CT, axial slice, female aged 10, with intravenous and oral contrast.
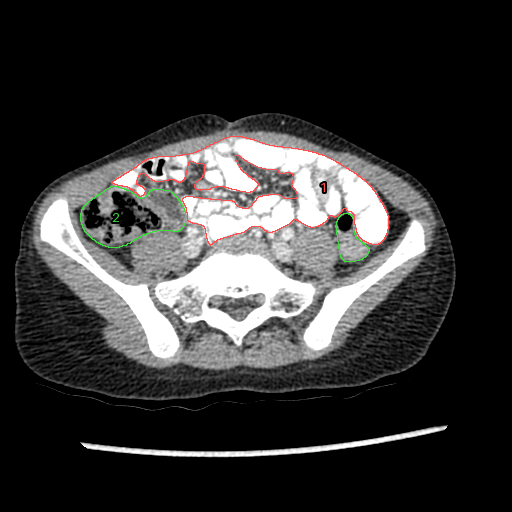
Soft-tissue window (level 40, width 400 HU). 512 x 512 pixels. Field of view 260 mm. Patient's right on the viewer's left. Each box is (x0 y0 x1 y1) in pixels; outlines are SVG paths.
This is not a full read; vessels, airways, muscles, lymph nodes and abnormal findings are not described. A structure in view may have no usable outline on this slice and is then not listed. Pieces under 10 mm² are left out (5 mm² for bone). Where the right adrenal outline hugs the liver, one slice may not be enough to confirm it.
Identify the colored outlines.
1: small intestine
2: large intestine
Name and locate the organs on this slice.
- Small intestine: outline M229 136L316 152L353 171L372 187L387 212L388 229L384 239L378 244L362 240L356 232L354 215L344 208L337 216L330 215L315 227L295 219L272 232L252 226L210 245L204 227L187 220L183 197L232 200L247 208L262 195L297 196L291 185V173L257 167L238 155L235 159L240 168L258 183L253 191L223 186L196 189L194 184L204 173V165L192 161L180 182L173 179L154 181L141 173L136 181L145 189L141 196L126 186L112 183L148 158L192 153Z; 37.5 cm²
- Large intestine: outline M110 186L124 188L141 198L152 189L171 191L185 211L183 227L178 231H153L119 247H108L96 242L82 227L81 209L89 200Z; (335 213 369 261); 14.8 cm²
- Bones: outline M60 199L67 203L71 225L92 259L118 281L132 288L140 286L146 288L155 308L170 323L178 339L179 344L172 355L169 357L155 355L149 347L142 325L125 300L85 266L41 238L43 217L49 207Z; outline M222 251L235 256L246 253L261 256L286 278L309 285L313 291L311 302L297 315L266 318L250 329L238 344L225 331L203 319L185 321L158 298L157 283L186 278L203 261Z with a hole M258 292L265 295L264 303L240 322L206 305L211 295L240 297Z; outline M414 221L423 230L425 247L423 251L408 258L363 291L338 320L326 346L320 349L310 347L304 339V333L322 308L326 296L334 289L351 285L374 272L394 252Z
- Skin surface: outline M260 113L286 114L324 128L403 169L432 197L451 242L455 280L445 318L421 359L400 373L356 387L287 393L226 392L169 401L109 397L59 385L36 374L25 362L16 342L14 271L24 220L38 195L67 172L183 118L200 114L239 118Z